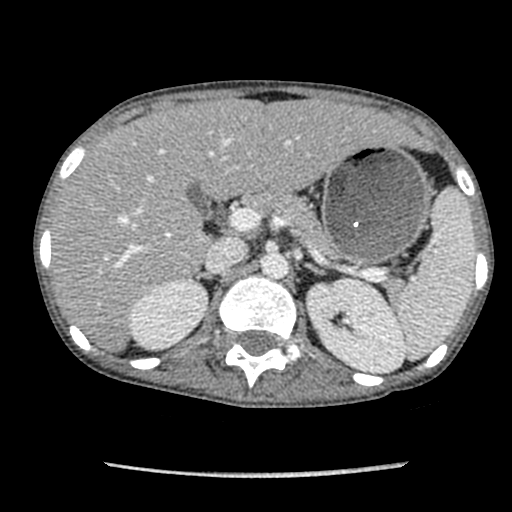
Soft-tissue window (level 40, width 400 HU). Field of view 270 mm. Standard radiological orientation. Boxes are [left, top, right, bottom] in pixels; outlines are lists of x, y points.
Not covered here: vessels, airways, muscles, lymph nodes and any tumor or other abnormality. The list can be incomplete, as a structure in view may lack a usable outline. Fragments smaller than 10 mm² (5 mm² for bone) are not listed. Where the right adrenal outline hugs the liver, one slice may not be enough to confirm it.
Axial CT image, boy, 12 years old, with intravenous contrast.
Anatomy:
Spinal canal: [241, 331, 271, 354]
Liver: outline 222,99 267,103 317,99 377,110 423,137 432,146 432,151 387,142 365,143 343,151 317,179 303,187 259,188 225,198 211,195 199,177 188,177 182,183 181,192 212,237 201,266 190,275 166,279 140,293 127,312 127,345 117,351 108,351 63,314 54,291 51,212 58,191 85,155 120,127 161,110
Gallbladder: outline 192,178 197,178 201,182 209,203 211,211 210,216 207,219 203,218 200,215 184,195 184,185 188,180
Spleen: outline 450,185 464,194 469,206 474,236 473,282 453,330 427,355 411,361 406,357 406,339 395,303 400,292 415,276 430,247 432,207 439,194
Stomach: outline 373,144 397,146 417,161 427,181 429,205 424,223 410,246 387,261 359,264 345,260 332,246 324,224 322,195 332,165 347,151
Pancreas: outline 266,189 289,192 309,202 317,214 327,241 339,260 329,259 321,254 289,221 270,211 262,211 244,205 240,200 245,194; outline 390,276 401,277 405,279 405,284 399,290 393,303 390,302 384,286 387,279
Right adrenal gland: [196, 271, 212, 279]
Left adrenal gland: [303, 261, 326, 275]
Right kidney: outline 184,279 201,284 207,293 207,305 198,324 168,348 151,350 140,346 132,337 128,325 133,304 145,292 162,283
Left kidney: outline 342,278 360,280 372,286 395,315 403,333 404,357 394,371 374,374 357,370 337,359 322,344 306,310 306,293 317,282
Bones: [40, 231, 50, 267]; outline 77,148 83,150 83,156 73,171 63,178 60,174 61,167 67,157; [70, 326, 90, 350]; [131, 358, 159, 369]; outline 250,277 269,280 280,285 289,294 295,308 295,320 286,339 266,329 254,328 237,331 226,327 220,315 221,303 239,281; outline 235,344 238,344 251,356 261,356 272,349 278,349 285,354 286,347 292,345 297,347 299,355 290,362 287,361 281,370 277,368 265,369 256,377 253,384 250,386 244,370 238,365 230,365 225,361 227,353; [353, 373, 382, 386]; [425, 345, 446, 366]; [457, 169, 473, 194]; [475, 254, 487, 288]
Skin surface: outline 220,80 320,82 380,93 427,114 458,148 473,171 483,196 493,243 493,274 472,330 452,361 437,376 419,386 359,403 254,409 108,377 83,363 64,343 46,309 33,255 38,209 58,160 81,133 124,100 161,88